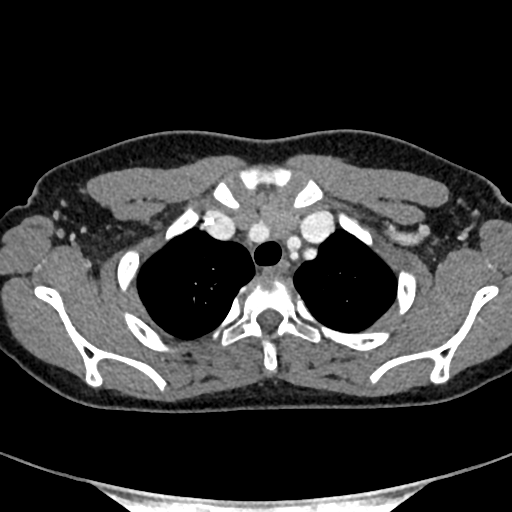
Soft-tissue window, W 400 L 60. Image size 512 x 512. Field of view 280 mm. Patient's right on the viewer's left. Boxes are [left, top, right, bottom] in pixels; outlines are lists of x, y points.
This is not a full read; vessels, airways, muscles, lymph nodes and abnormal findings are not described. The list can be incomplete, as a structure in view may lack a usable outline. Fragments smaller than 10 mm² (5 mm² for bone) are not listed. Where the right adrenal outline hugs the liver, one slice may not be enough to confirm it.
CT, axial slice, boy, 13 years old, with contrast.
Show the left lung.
Outline 338,230 364,244 395,279 395,295 391,304 369,325 357,331 340,331 319,321 294,284 296,271 305,262 314,260 320,246.
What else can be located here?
- Right lung: outline 190,230 204,232 220,242 234,242 242,246 253,264 253,274 239,287 225,316 212,329 188,339 167,331 154,320 140,296 138,277 153,256
- Spinal canal: [257, 309, 280, 330]
- Esophagus: [263, 260, 290, 275]
- Skeleton: outline 38,286 51,288 59,294 71,324 87,342 105,352 146,364 165,382 163,388 160,389 156,383 141,370 123,361 109,357 101,358 96,363 96,369 101,377 101,383 98,385 90,384 86,380 86,368 82,355 70,337 58,311 51,304 35,294 34,291; [118, 252, 138, 289]; outline 126,314 131,314 142,321 157,335 159,340 166,349 152,349 143,344 129,328 125,318; outline 189,209 197,215 197,220 195,223 180,233 177,233 168,238 166,237 168,229; outline 220,183 225,184 231,193 232,197 237,202 238,206 236,208 232,208 225,205 214,196 214,192; outline 275,282 279,282 285,287 294,307 295,317 316,330 319,334 319,340 314,341 288,331 281,334 278,333 278,327 283,320 283,316 276,309 267,307 255,319 261,332 260,335 247,335 224,345 222,343 224,331 243,317 244,305 251,293 258,286 264,291 271,292 276,286; [223, 299, 239, 325]; [241, 170, 290, 188]; [264, 342, 276, 369]; [294, 181, 321, 207]; [297, 301, 311, 319]; outline 323,328 342,334 365,334 382,332 387,334 387,338 381,344 375,347 366,350 361,350 350,347 327,336 323,332; outline 341,215 353,221 360,228 366,231 371,237 371,242 366,243 345,229 340,224; outline 486,286 496,287 497,293 488,300 475,315 470,328 451,357 448,368 448,377 444,381 435,382 430,378 435,365 435,361 430,357 421,357 400,363 386,370 375,382 370,379 370,376 379,367 390,360 401,356 432,350 446,343 463,325 476,293; [398, 272, 415, 313]
- Outer skin contour: outline 338,128 377,132 410,142 480,174 510,198 510,375 456,399 414,407 146,413 99,409 71,401 1,354 1,213 24,200 49,170 111,144 164,130 207,130 255,139 274,139